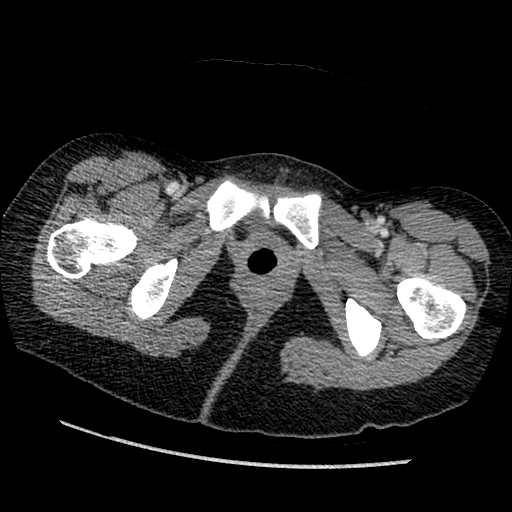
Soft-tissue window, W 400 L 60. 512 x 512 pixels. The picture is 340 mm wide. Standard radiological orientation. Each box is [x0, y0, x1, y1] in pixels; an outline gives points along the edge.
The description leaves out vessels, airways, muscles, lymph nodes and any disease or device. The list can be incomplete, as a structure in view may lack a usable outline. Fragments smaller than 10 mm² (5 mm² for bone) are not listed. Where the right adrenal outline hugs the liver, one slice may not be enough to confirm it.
Axial CT, 16 y, female, IV contrast given.
Anatomy:
- Rectum: [240, 277, 289, 317]; 6.5 cm²
- Uterus and cervix: [232, 234, 293, 277]; 9.8 cm²
- Right proximal femur: outline 85,220 129,229 136,236 136,244 129,253 119,259 103,263 93,262 83,275 68,277 56,270 49,262 47,256 49,239 51,234 62,226; 15.9 cm²
- Left proximal femur: outline 408,278 425,280 434,287 462,299 464,312 458,326 452,332 441,337 423,337 416,330 414,321 397,297 398,284; 12.4 cm²
- Other bones: [131, 259, 177, 319]; outline 226,181 229,181 238,188 253,194 256,196 257,200 263,197 266,198 269,206 268,216 267,217 264,214 264,211 258,205 255,205 229,227 222,230 214,230 210,226 210,214 207,209 207,203 220,185; [273, 194, 321, 249]; [345, 298, 381, 356]
- Skin surface: outline 100,132 142,138 197,160 260,152 284,154 321,166 352,186 370,192 443,186 481,200 510,230 510,296 489,359 470,394 455,408 408,427 378,429 334,439 283,439 227,433 149,413 107,395 21,349 14,338 1,296 1,217 30,175 55,150 76,138